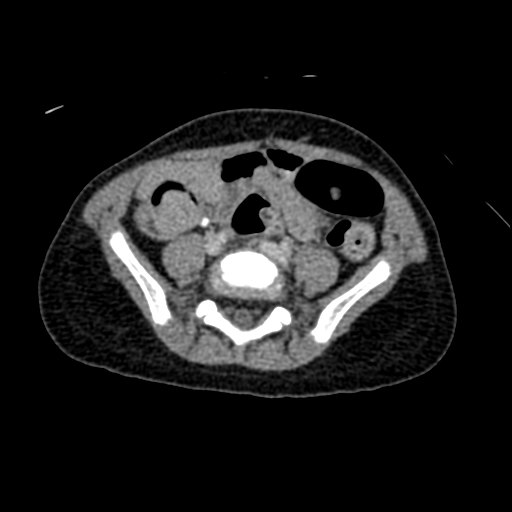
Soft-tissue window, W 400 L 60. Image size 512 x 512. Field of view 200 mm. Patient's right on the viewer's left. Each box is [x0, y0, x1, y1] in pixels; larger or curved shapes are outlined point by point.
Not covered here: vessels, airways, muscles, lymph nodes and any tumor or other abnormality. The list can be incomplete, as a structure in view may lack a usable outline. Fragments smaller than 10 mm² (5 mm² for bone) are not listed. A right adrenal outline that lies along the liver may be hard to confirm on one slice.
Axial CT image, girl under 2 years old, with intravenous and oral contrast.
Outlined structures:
- Small intestine: outline 260,146 279,147 306,156 291,177 291,194 281,202 259,189 247,189 235,199 224,221 196,226 168,240 153,239 135,224 136,189 146,173 158,164 169,160 209,158
- Large intestine: outline 317,158 367,170 381,184 386,202 382,211 369,221 375,227 375,243 369,255 354,260 332,248 325,240 327,229 324,226 317,227 312,238 305,241 297,239 287,229 274,235 251,238 239,237 231,231 228,219 243,195 257,191 280,205 294,194 292,181 300,166
- Bones: outline 116,232 120,232 122,234 134,257 162,289 165,297 165,303 170,315 170,317 163,324 156,323 154,321 142,288 126,264 112,248 110,240 112,235; outline 205,300 212,301 215,304 216,310 234,327 241,331 255,329 261,325 277,307 281,307 289,313 290,321 287,324 283,323 277,330 266,333 258,338 250,339 242,344 237,344 218,327 206,323 203,319 203,316 199,317 196,314 198,306; [220, 251, 277, 289]; outline 382,260 389,266 388,276 363,294 346,310 326,341 316,341 311,332 317,325 320,315 327,305 359,283
- Skin surface: outline 255,107 311,112 359,130 395,160 419,193 437,228 456,304 456,322 449,346 439,361 424,373 368,391 302,398 258,397 176,387 99,369 67,355 49,335 38,301 40,269 66,212 87,183 110,165 180,124 212,112